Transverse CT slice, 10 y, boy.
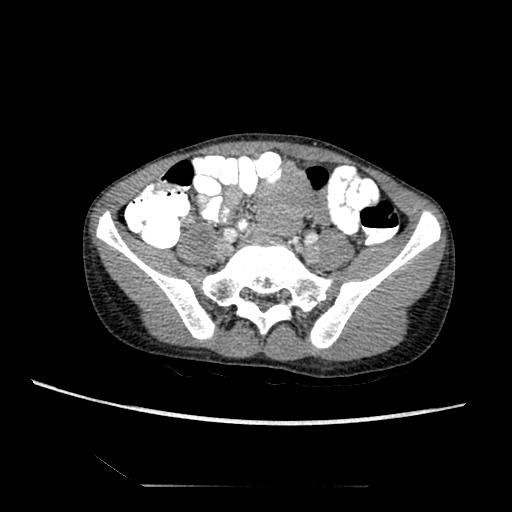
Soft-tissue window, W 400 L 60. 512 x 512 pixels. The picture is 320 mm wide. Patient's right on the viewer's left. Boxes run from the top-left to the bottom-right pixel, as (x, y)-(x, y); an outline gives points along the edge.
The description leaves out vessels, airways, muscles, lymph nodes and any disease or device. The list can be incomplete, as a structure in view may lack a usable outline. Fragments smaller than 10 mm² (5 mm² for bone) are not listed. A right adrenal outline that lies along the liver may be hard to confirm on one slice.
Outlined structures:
Large bowel: outline (184, 159) (191, 160) (194, 170) (189, 189) (189, 210) (174, 245) (167, 248) (159, 247) (143, 240) (127, 226) (124, 209) (136, 195) (170, 166); (305, 167)-(329, 190); (360, 198)-(399, 245); area 22.7 cm²
Small bowel: outline (267, 151) (293, 162) (303, 172) (313, 192) (325, 188) (333, 171) (342, 165) (354, 166) (371, 178) (377, 186) (378, 197) (359, 208) (357, 238) (352, 239) (336, 225) (318, 226) (312, 221) (306, 221) (295, 236) (283, 237) (264, 232) (242, 232) (230, 225) (217, 225) (190, 216) (196, 171) (194, 156) (253, 157); area 45.5 cm²
Bone: outline (107, 211) (121, 239) (133, 254) (158, 273) (185, 280) (190, 285) (197, 302) (214, 325) (213, 333) (210, 337) (205, 339) (194, 337) (165, 292) (152, 278) (122, 252) (96, 235) (99, 220); outline (250, 245) (280, 245) (288, 249) (310, 273) (331, 280) (325, 298) (307, 311) (298, 305) (291, 305) (289, 318) (273, 323) (265, 333) (261, 333) (253, 321) (237, 313) (238, 307) (234, 303) (220, 305) (206, 295) (202, 289) (203, 280) (221, 271) (231, 258) with a hole (244, 286) (259, 293) (285, 287) (291, 292) (292, 300) (286, 306) (278, 304) (263, 312) (254, 303) (239, 296); outline (425, 211) (436, 219) (440, 227) (439, 238) (394, 270) (372, 289) (356, 306) (339, 335) (329, 346) (324, 348) (315, 346) (310, 339) (310, 333) (316, 321) (335, 303) (341, 286) (349, 281) (369, 279) (392, 262) (411, 238)
Body surface (skin): outline (252, 132) (306, 136) (333, 144) (389, 172) (440, 206) (453, 237) (453, 291) (437, 337) (414, 361) (395, 369) (351, 378) (314, 378) (264, 367) (219, 365) (152, 355) (125, 344) (102, 323) (88, 292) (82, 253) (84, 222) (93, 201) (113, 182) (152, 160) (219, 136)